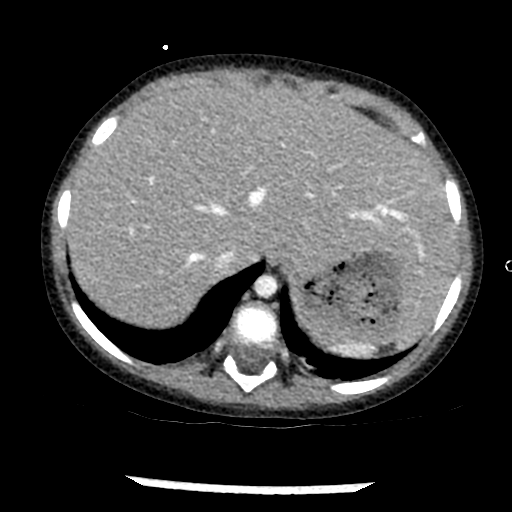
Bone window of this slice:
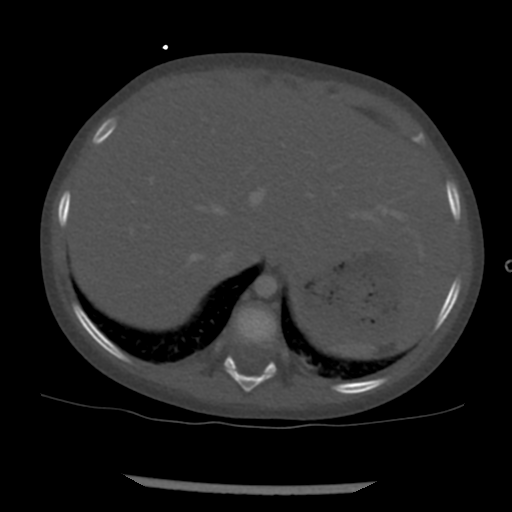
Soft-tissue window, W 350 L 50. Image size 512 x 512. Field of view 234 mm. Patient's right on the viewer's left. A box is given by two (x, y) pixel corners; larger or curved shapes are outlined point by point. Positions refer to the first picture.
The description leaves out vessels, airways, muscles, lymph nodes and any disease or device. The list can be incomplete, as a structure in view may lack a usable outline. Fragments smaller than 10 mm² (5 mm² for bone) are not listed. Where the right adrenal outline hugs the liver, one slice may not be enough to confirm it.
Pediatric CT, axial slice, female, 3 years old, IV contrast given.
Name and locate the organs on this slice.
Right lung: outline (257, 264) (261, 269) (259, 274) (239, 296) (217, 336) (202, 349) (196, 349) (174, 361) (155, 363) (129, 353) (88, 316) (79, 298) (81, 293) (96, 310) (124, 326) (144, 332) (173, 332) (187, 324) (202, 309) (203, 302) (214, 288). Left lung at outline (284, 301) (295, 327) (303, 335) (309, 345) (319, 353) (346, 362) (351, 362) (353, 360) (356, 362) (390, 360) (390, 363) (382, 369) (350, 379) (343, 379) (339, 375) (333, 377) (321, 375) (319, 370) (322, 365) (320, 363) (316, 365) (311, 363) (312, 357) (310, 355) (307, 355) (301, 350) (296, 352) (288, 346) (282, 332) (282, 305). Esophagus: (265, 245)-(288, 266). Liver at outline (206, 86) (263, 87) (321, 96) (347, 106) (401, 136) (431, 160) (443, 179) (455, 231) (458, 264) (439, 310) (417, 341) (404, 349) (396, 346) (402, 323) (405, 282) (395, 255) (380, 247) (352, 253) (288, 279) (284, 266) (291, 258) (290, 247) (286, 243) (273, 243) (256, 260) (213, 283) (181, 322) (168, 327) (152, 328) (129, 323) (103, 311) (87, 296) (72, 269) (68, 228) (72, 197) (88, 161) (96, 148) (141, 101) (169, 91). Spleen at (326, 343)-(378, 358). Stomach: outline (370, 250) (387, 252) (399, 270) (402, 303) (395, 339) (388, 344) (328, 343) (313, 339) (301, 327) (294, 312) (289, 292) (292, 281). The bones are at (57, 190)-(70, 227); outline (73, 304) (76, 304) (81, 309) (94, 326) (130, 362) (120, 359) (111, 354) (104, 349) (86, 331) (74, 312); (92, 118)-(116, 144); outline (228, 356) (230, 356) (234, 361) (236, 370) (240, 374) (246, 376) (261, 375) (266, 366) (270, 362) (272, 362) (275, 365) (276, 369) (271, 377) (262, 381) (249, 391) (246, 391) (226, 371) (224, 362); (237, 308)-(275, 342); outline (379, 378) (385, 378) (386, 380) (377, 387) (364, 392) (344, 394) (332, 388) (333, 386) (342, 383) (366, 381); outline (456, 278) (460, 280) (460, 288) (456, 301) (446, 318) (435, 330) (434, 328) (436, 324) (436, 319) (440, 309) (453, 281); (446, 181)-(460, 221). Skin surface at outline (221, 53) (298, 58) (350, 70) (391, 86) (428, 117) (467, 179) (477, 208) (483, 246) (482, 273) (475, 302) (463, 329) (443, 359) (419, 382) (386, 402) (351, 415) (307, 420) (242, 419) (191, 411) (140, 393) (98, 369) (70, 341) (52, 310) (42, 270) (42, 214) (50, 185) (70, 144) (108, 100) (143, 73) (172, 60).